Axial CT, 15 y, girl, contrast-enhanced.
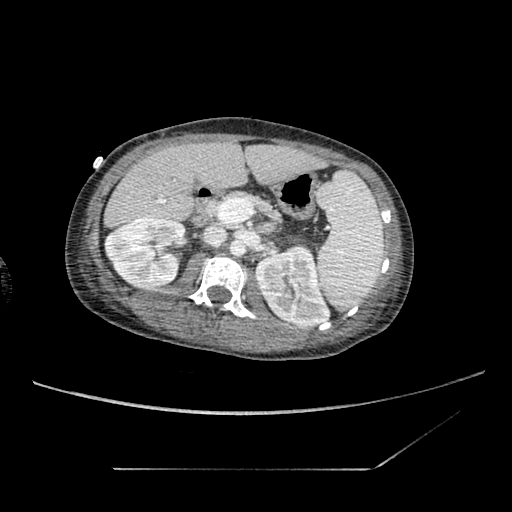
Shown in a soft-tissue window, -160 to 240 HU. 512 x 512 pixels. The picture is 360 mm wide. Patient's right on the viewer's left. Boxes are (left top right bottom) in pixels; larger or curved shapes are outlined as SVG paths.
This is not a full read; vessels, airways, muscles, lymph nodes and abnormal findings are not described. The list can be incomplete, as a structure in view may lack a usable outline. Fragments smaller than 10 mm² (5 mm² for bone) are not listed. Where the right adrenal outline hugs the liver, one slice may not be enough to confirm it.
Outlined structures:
- Vertebral canal: (208 286 230 303)
- Liver: outline M194 143H235L242 150L247 145H280L309 153L328 165L298 171L268 185L260 184L250 171L245 183L224 188L210 187L194 177L192 211L184 220L141 215L112 228L104 225L108 201L132 168L151 154Z
- Spleen: outline M341 169L356 174L375 198L383 229V251L372 288L357 303L338 312L324 297L318 278L317 255L331 227L318 204L316 193L335 171Z
- Stomach: (274 171 317 220)
- Pancreas: outline M229 191L248 192L264 200L274 207L281 215V223L276 222L262 213L248 198L244 196H233L224 199L217 208V218L225 223V226L222 227L215 225L212 222L210 216L204 211V208L212 199H218Z
- Duodenum: outline M200 187H206L212 190L220 191V194L218 197H212L209 199L202 208V211L210 219L208 223L200 227H195L192 225L191 221L195 212L194 195Z
- Small bowel: (255 221 277 234)
- Right kidney: outline M146 217L172 220L185 228L184 234L166 247L169 253L179 256L175 277L169 283L153 288H139L127 282L116 271L105 250L106 238L112 231Z
- Left kidney: outline M296 245H303L311 252L317 284L330 313L325 321L315 325L291 323L276 315L262 295L256 279V267L263 259L281 254Z
- Bone: outline M220 257L233 260L244 272L245 278L240 291V301L254 317H242L224 307L232 297V293L224 285L214 284L206 289V295L211 305H208L203 301L197 304L190 297L201 285L204 274L203 270L206 266L205 262L209 259Z; (320 322 329 329); (348 306 357 315); (381 210 389 222); (381 259 388 272)
- Body surface (skin): outline M227 116L267 120L321 134L365 154L386 173L409 218L413 237V269L405 299L383 330L327 357L265 361L138 335L103 319L78 298L66 269V234L76 199L91 172L106 163L109 152L136 136L186 122Z